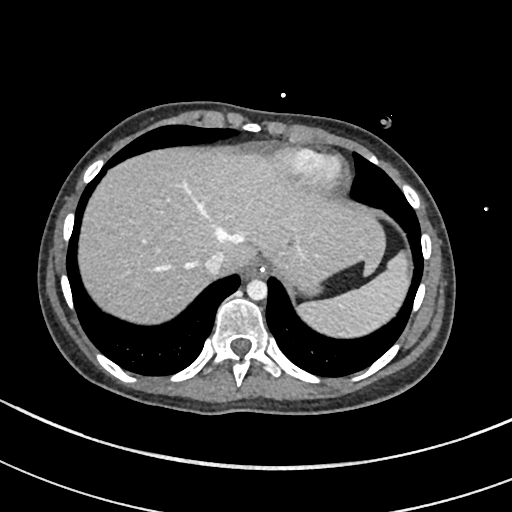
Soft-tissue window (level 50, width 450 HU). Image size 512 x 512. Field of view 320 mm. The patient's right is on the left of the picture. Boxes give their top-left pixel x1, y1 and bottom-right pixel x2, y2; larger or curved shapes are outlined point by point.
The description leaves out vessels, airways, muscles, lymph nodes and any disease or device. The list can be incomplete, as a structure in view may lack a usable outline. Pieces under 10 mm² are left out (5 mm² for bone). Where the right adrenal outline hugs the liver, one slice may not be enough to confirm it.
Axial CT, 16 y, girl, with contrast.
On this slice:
Vertebral canal at outline [237, 338, 245, 338, 250, 342, 250, 348, 246, 353, 236, 354, 232, 350, 231, 343]. Right lung: outline [163, 126, 216, 128, 231, 133, 213, 141, 152, 148, 126, 157, 104, 171, 87, 198, 77, 234, 75, 261, 83, 289, 104, 314, 135, 326, 160, 326, 178, 317, 211, 284, 229, 276, 238, 277, 239, 284, 217, 306, 209, 334, 188, 365, 174, 373, 145, 375, 119, 365, 92, 342, 74, 306, 66, 258, 76, 209, 87, 186, 115, 154, 142, 135]. The left lung is at outline [355, 154, 381, 169, 415, 213, 423, 267, 409, 316, 397, 338, 374, 361, 357, 371, 337, 376, 318, 375, 291, 361, 270, 330, 266, 320, 268, 281, 274, 278, 283, 287, 296, 316, 308, 328, 327, 338, 355, 340, 379, 330, 397, 316, 414, 276, 414, 257, 407, 232, 382, 208, 358, 201, 350, 193, 356, 176]. Heart: outline [260, 140, 279, 140, 322, 146, 337, 151, 347, 164, 349, 186, 340, 193, 329, 193, 302, 183, 284, 172, 264, 155, 248, 151, 245, 148, 248, 142]. Esophagus: outline [254, 261, 262, 261, 268, 266, 268, 273, 265, 277, 252, 278, 246, 276, 246, 269, 248, 265]. The liver is at outline [178, 147, 218, 149, 263, 157, 299, 184, 371, 216, 381, 225, 385, 237, 381, 260, 367, 276, 364, 276, 366, 260, 361, 259, 314, 285, 298, 289, 257, 253, 238, 269, 209, 282, 179, 312, 161, 322, 137, 323, 106, 311, 86, 288, 78, 259, 81, 225, 90, 198, 105, 176, 122, 162, 149, 152]. The spleen is at outline [401, 250, 405, 252, 407, 262, 405, 293, 397, 310, 382, 325, 361, 335, 332, 336, 313, 328, 298, 313, 299, 304, 339, 296, 365, 285, 385, 271, 388, 268, 387, 263]. Stomach at x1=299 y1=284 x2=323 y2=297. Bone: x1=61 y1=276 x2=72 y2=307; x1=63 y1=214 x2=73 y2=240; x1=84 y1=160 x2=102 y2=182; outline [98, 355, 105, 357, 117, 365, 124, 373, 134, 378, 135, 380, 131, 382, 125, 382, 110, 373, 98, 361]; outline [238, 298, 251, 302, 258, 308, 267, 334, 266, 342, 269, 344, 272, 338, 290, 362, 316, 377, 319, 380, 317, 382, 306, 382, 290, 375, 265, 350, 263, 353, 273, 366, 279, 369, 279, 375, 276, 376, 267, 370, 266, 363, 251, 357, 241, 383, 237, 385, 233, 367, 246, 361, 245, 356, 252, 346, 251, 341, 245, 337, 236, 337, 230, 342, 230, 348, 238, 359, 225, 358, 217, 362, 215, 361, 217, 353, 214, 350, 193, 376, 181, 381, 172, 381, 174, 375, 188, 367, 199, 356, 205, 342, 212, 339, 216, 332, 221, 307]; x1=244 y1=124 x2=260 y2=131; outline [395, 345, 398, 346, 397, 351, 395, 355, 386, 364, 364, 378, 358, 380, 353, 379, 365, 373, 379, 358]; x1=403 y1=186 x2=419 y2=208; x1=414 y1=284 x2=425 y2=310; x1=421 y1=234 x2=431 y2=258. Body surface (skin) at outline [198, 100, 223, 102, 258, 111, 322, 116, 353, 124, 376, 134, 421, 179, 441, 215, 449, 239, 455, 269, 455, 308, 449, 336, 439, 358, 408, 389, 384, 401, 336, 413, 275, 415, 238, 411, 199, 415, 141, 405, 109, 393, 81, 375, 62, 354, 48, 330, 38, 296, 40, 243, 62, 185, 80, 159, 123, 120, 154, 106].